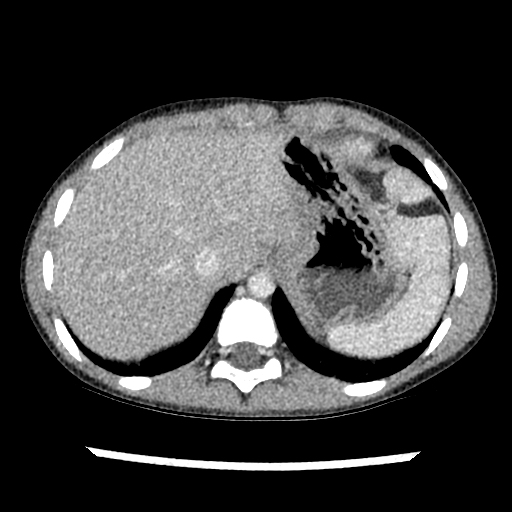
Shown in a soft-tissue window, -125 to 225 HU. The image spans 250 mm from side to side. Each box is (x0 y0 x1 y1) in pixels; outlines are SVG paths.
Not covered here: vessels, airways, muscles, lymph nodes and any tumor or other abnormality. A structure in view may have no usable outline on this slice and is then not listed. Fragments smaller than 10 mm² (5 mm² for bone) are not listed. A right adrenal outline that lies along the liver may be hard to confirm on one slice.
Pediatric CT, axial slice, 4-year-old girl, IV contrast given.
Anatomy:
- Liver: outline M190 128L263 129L281 133L283 137L277 158L295 220L293 240L289 245L272 247L255 270L220 286L192 329L177 342L135 360L105 357L76 336L58 303L55 254L61 228L76 195L111 159L152 134Z
- Right lung: (92 357 125 371); outline M228 288H231L232 291L221 309L213 332L192 359L164 371L157 370L154 373H148L143 370V364L150 358L170 351L184 343L197 330L216 295Z
- Spinal canal: (230 341 262 370)
- Left lung: outline M277 290L282 292L304 333L316 345L341 358L375 364L394 358L423 343L425 345L421 352L404 367L374 379L354 380L342 378L335 373H322L299 359L282 337L272 309V297Z; outline M395 146H399L406 150L420 163L428 176L427 180L409 167L399 163L394 158L391 150Z
- Stomach: outline M298 130L307 132L355 174L383 208L391 240L406 266L408 282L399 299L374 319L331 324L322 329L303 315L279 275L282 259L293 245L297 232L280 150L285 138Z
- Heart: (322 130 389 162)
- Spleen: outline M389 160L412 173L429 191V195L419 203L399 202L397 213L406 217L437 213L445 220L450 242L447 293L437 320L422 340L385 357H353L331 348L327 331L339 325L375 322L403 298L411 281L408 264L396 244L388 219L391 202L382 184L384 170L372 172L361 165Z
- Bones: (42 251 54 289); outline M67 189H71L73 191V199L70 204L68 212L61 222L56 226L54 224L55 209L58 200Z; outline M56 319L61 321L73 340L78 350L81 359L80 360L76 359L65 348L58 337L55 329Z; outline M120 138H122L123 141L119 151L102 166L98 168H93L92 163L95 157L105 147Z; (119 376 150 390); outline M272 358L276 359L279 362L281 368L280 375L274 378H269L258 382L247 392L242 391L230 379L225 377H214L211 374L213 367L220 361H224L234 368L248 372L254 369H261Z; (218 298 276 346); (344 381 385 396); (425 159 447 189); outline M446 318H449L451 321L447 332L434 349L428 354H426V351L430 346V343L435 333Z; (453 212 468 246); (455 263 468 296)
- Skin surface: outline M210 97L269 100L342 98L377 108L422 136L469 193L493 253L497 279L495 306L486 329L473 347L437 375L391 399L353 413L320 419L239 421L169 414L116 400L71 373L38 333L21 290L22 250L38 206L64 169L120 123L163 104Z